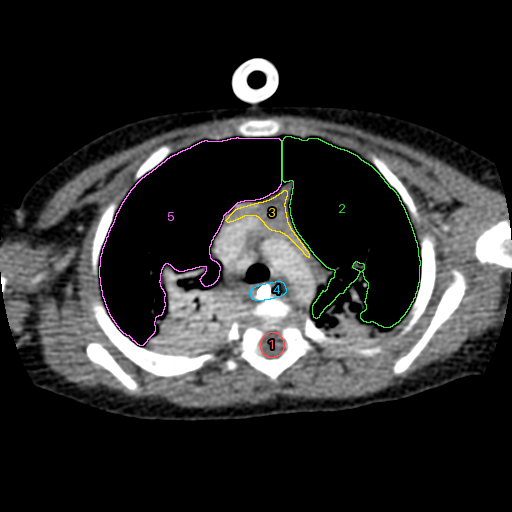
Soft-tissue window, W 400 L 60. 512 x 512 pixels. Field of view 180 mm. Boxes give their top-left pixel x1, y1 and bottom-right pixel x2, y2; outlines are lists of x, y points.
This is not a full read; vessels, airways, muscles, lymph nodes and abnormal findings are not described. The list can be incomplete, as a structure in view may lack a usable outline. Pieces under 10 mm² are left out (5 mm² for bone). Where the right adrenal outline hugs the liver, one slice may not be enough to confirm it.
Pediatric CT, axial slice, boy under 2 years old, IV and oral contrast given.
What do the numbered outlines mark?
1: spinal canal
2: left lung
3: thymus
4: esophagus
5: right lung
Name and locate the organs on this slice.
The spinal canal is at x1=260 y1=332 x2=284 y2=357. Right lung at outline [236, 137, 281, 140, 281, 184, 263, 198, 238, 202, 223, 216, 209, 247, 210, 257, 220, 266, 219, 276, 213, 284, 204, 286, 199, 279, 206, 270, 205, 266, 184, 271, 178, 271, 167, 263, 163, 266, 159, 281, 165, 293, 165, 306, 162, 314, 155, 318, 154, 333, 139, 345, 123, 333, 110, 316, 100, 285, 100, 256, 116, 213, 135, 184, 170, 156, 204, 140, 221, 141]; 23.8 cm². Left lung at outline [285, 136, 302, 140, 318, 138, 357, 155, 371, 165, 398, 195, 417, 242, 420, 265, 415, 297, 405, 314, 392, 326, 383, 327, 360, 318, 360, 313, 366, 308, 364, 301, 368, 287, 361, 271, 319, 317, 313, 317, 312, 305, 327, 288, 335, 271, 313, 254, 292, 222, 289, 204, 293, 182, 282, 180, 282, 140]; 20.6 cm². The thymus is at outline [283, 190, 287, 191, 284, 204, 287, 221, 291, 229, 308, 251, 309, 257, 306, 256, 286, 235, 279, 231, 269, 229, 255, 215, 245, 215, 229, 222, 225, 220, 235, 209, 268, 200]; 1.9 cm². The esophagus is at x1=250 y1=281 x2=286 y2=300. The bones are at outline [92, 343, 97, 343, 101, 345, 112, 357, 119, 367, 136, 384, 136, 387, 134, 389, 128, 388, 108, 369, 90, 359, 87, 354, 87, 348]; x1=92 y1=206 x2=113 y2=265; outline [95, 306, 100, 306, 116, 329, 139, 348, 163, 355, 186, 356, 189, 358, 196, 358, 207, 354, 211, 356, 193, 370, 170, 376, 156, 375, 126, 356, 111, 341, 95, 316]; x1=137 y1=148 x2=168 y2=176; x1=227 y1=361 x2=235 y2=369; x1=230 y1=326 x2=237 y2=337; x1=240 y1=119 x2=280 y2=135; outline [288, 327, 296, 328, 309, 347, 305, 353, 280, 372, 275, 378, 272, 378, 254, 367, 242, 356, 243, 336, 247, 329, 255, 328, 262, 333, 257, 343, 258, 354, 267, 360, 278, 359, 288, 348, 287, 342, 283, 337, 283, 331]; x1=254 y1=296 x2=289 y2=321; x1=305 y1=319 x2=326 y2=341; outline [375, 159, 382, 162, 403, 186, 413, 203, 415, 213, 410, 209, 397, 189, 389, 182, 376, 165, 374, 161]; outline [455, 271, 462, 276, 465, 286, 463, 295, 457, 307, 435, 330, 410, 364, 403, 371, 396, 372, 394, 370, 396, 363, 411, 351, 429, 327, 443, 295, 456, 279, 456, 276, 454, 274]; outline [426, 238, 431, 242, 434, 253, 435, 277, 433, 287, 424, 310, 416, 321, 408, 329, 406, 329, 414, 316, 414, 305, 421, 285, 422, 243]; x1=476 y1=221 x2=511 y2=267. Skin surface: outline [250, 104, 337, 107, 386, 114, 439, 132, 492, 162, 505, 206, 510, 212, 511, 265, 499, 333, 480, 373, 408, 397, 352, 409, 211, 420, 127, 417, 53, 393, 34, 382, 14, 339, 4, 300, 6, 277, 0, 261, 0, 240, 6, 208, 17, 204, 29, 188, 59, 162, 120, 126, 161, 114, 240, 108].